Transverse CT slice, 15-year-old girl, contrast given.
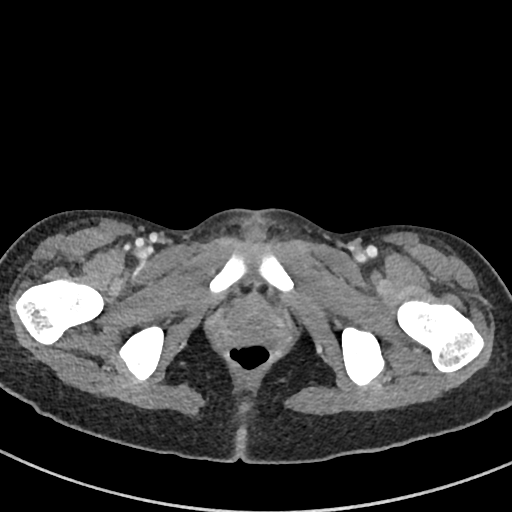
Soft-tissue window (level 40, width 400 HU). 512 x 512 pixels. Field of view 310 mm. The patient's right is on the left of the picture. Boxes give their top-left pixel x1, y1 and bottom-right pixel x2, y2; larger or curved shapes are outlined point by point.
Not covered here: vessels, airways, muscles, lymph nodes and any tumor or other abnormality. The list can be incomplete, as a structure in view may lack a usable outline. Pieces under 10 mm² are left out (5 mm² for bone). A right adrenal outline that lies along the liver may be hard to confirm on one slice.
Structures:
- Right proximal femur: outline [54, 281, 87, 286, 100, 295, 103, 304, 101, 311, 95, 317, 66, 327, 54, 342, 43, 344, 27, 330, 18, 315, 16, 304, 30, 288]
- Urinary bladder: outline [248, 300, 265, 304, 274, 314, 279, 326, 272, 335, 260, 339, 244, 339, 231, 335, 226, 331, 225, 320, 230, 310, 240, 302]
- Rectum: outline [254, 343, 266, 344, 271, 350, 271, 359, 266, 365, 259, 369, 249, 373, 241, 373, 226, 357, 226, 349, 232, 344]
- Left proximal femur: outline [410, 301, 451, 306, 471, 323, 481, 337, 482, 346, 479, 352, 458, 369, 453, 371, 439, 369, 434, 364, 431, 349, 411, 337, 398, 323, 398, 309]
- Other bones: outline [150, 327, 158, 327, 163, 333, 161, 352, 155, 369, 145, 379, 139, 380, 129, 370, 119, 353, 125, 343, 132, 336]; outline [234, 256, 242, 261, 244, 266, 243, 273, 225, 289, 218, 292, 212, 291, 210, 288, 211, 281, 223, 269, 228, 261]; outline [271, 256, 276, 259, 292, 281, 293, 286, 290, 289, 282, 290, 273, 285, 263, 276, 260, 271, 263, 260]; outline [348, 327, 359, 331, 369, 332, 377, 341, 383, 360, 383, 367, 379, 373, 363, 385, 359, 385, 352, 380, 346, 371, 342, 350, 342, 333]
- Skin surface: outline [236, 208, 288, 210, 324, 228, 341, 232, 394, 224, 422, 226, 452, 234, 468, 243, 510, 288, 510, 408, 465, 429, 384, 451, 313, 463, 257, 465, 189, 459, 120, 445, 62, 425, 1, 391, 0, 257, 30, 227, 61, 212, 111, 210, 183, 229, 216, 213]